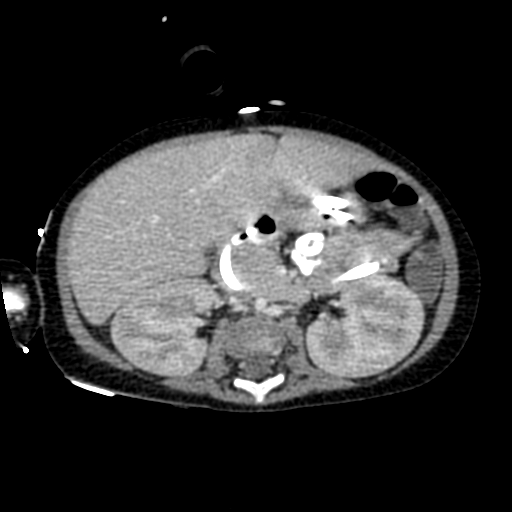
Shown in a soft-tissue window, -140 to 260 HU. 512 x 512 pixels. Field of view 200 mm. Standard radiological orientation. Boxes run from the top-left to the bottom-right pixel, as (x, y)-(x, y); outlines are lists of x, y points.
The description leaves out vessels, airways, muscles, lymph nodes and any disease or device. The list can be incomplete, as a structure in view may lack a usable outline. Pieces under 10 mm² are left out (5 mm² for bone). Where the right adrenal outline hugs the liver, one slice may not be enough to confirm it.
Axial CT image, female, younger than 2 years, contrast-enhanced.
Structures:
- Liver: outline (241, 133) (266, 133) (277, 137) (304, 135) (357, 151) (379, 164) (345, 184) (257, 211) (204, 252) (207, 268) (203, 273) (145, 285) (120, 302) (102, 324) (90, 324) (76, 303) (65, 265) (72, 219) (88, 190) (110, 169) (143, 152)
- Right kidney: outline (193, 277) (207, 281) (221, 299) (217, 308) (203, 315) (204, 322) (196, 332) (198, 337) (207, 338) (205, 357) (200, 367) (188, 375) (168, 377) (145, 371) (125, 359) (109, 334) (114, 312) (150, 286)
- Duodenum: outline (266, 210) (271, 210) (275, 214) (283, 234) (248, 254) (243, 266) (245, 275) (249, 282) (257, 287) (309, 286) (312, 292) (308, 299) (288, 301) (234, 294) (222, 289) (211, 276) (216, 250) (223, 240) (246, 220)
- Spinal canal: (241, 355)-(271, 379)
- Pancreas: (246, 247)-(290, 285)
- Stomach: outline (338, 191) (351, 191) (360, 198) (368, 211) (366, 223) (354, 227) (320, 231) (286, 232) (281, 227) (277, 216) (278, 210) (322, 194)
- Small intestine: outline (374, 222) (387, 224) (408, 236) (417, 229) (424, 237) (398, 258) (400, 268) (397, 272) (380, 271) (380, 262) (369, 259) (350, 267) (331, 281) (332, 284) (348, 282) (341, 289) (327, 297) (314, 299) (313, 286) (285, 255) (287, 242) (299, 234) (349, 230)
- Left kidney: outline (374, 275) (400, 281) (421, 302) (424, 322) (415, 346) (396, 364) (367, 376) (343, 377) (320, 369) (308, 354) (306, 328) (316, 320) (337, 321) (344, 310) (341, 292) (356, 280)
- Large intestine: outline (380, 168) (397, 174) (419, 193) (429, 221) (429, 228) (425, 232) (417, 227) (413, 227) (410, 233) (403, 231) (389, 214) (372, 209) (350, 187) (350, 184) (362, 175); (404, 238)-(443, 304)
- Skeleton: (5, 291)-(23, 310); (234, 374)-(283, 401)
- Outer skin contour: outline (245, 108) (312, 112) (360, 128) (404, 155) (452, 204) (477, 255) (480, 292) (473, 325) (462, 349) (436, 377) (391, 395) (285, 411) (229, 412) (183, 408) (101, 394) (80, 387) (61, 372) (41, 347) (22, 339) (13, 330) (1, 308) (4, 304) (1, 261) (22, 259) (33, 251) (53, 206) (89, 164) (124, 138) (159, 122)